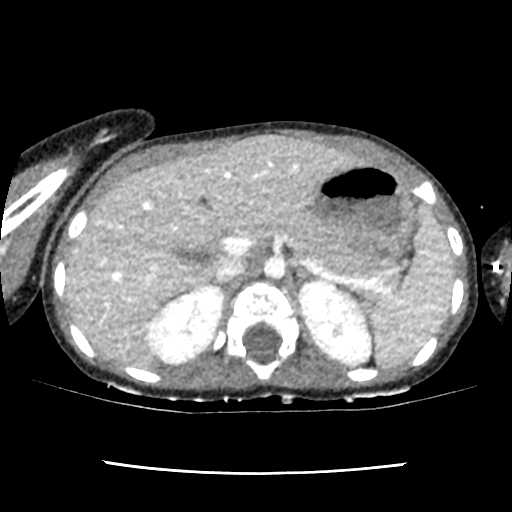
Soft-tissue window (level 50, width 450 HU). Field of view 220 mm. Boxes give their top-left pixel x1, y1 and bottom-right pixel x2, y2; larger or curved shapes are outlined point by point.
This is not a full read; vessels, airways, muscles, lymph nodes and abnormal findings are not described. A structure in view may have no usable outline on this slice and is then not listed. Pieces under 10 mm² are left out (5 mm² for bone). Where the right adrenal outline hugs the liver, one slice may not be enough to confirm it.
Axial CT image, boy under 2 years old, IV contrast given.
Anatomy:
- Liver: outline [260, 135, 282, 135, 320, 144, 357, 156, 364, 162, 325, 176, 296, 209, 283, 217, 200, 244, 173, 243, 169, 251, 174, 256, 205, 268, 209, 276, 206, 282, 170, 298, 149, 319, 144, 341, 156, 366, 133, 367, 96, 351, 68, 305, 66, 267, 74, 243, 99, 201, 116, 184, 142, 168]; 55.1 cm²
- Right kidney: outline [203, 285, 218, 286, 226, 294, 221, 321, 213, 339, 203, 351, 184, 363, 171, 365, 158, 360, 151, 353, 147, 343, 147, 331, 151, 321, 170, 301]; 8.2 cm²
- Gallbladder: x1=170 y1=243 x2=224 y2=269; 1.8 cm²
- Spinal canal: x1=242 y1=323 x2=282 y2=360
- Pancreas: outline [291, 214, 298, 222, 313, 227, 367, 260, 372, 262, 394, 260, 396, 263, 369, 278, 352, 277, 318, 264, 287, 233, 276, 231, 268, 235, 262, 235, 258, 232, 257, 228, 259, 226]; 5.4 cm²
- Stomach: outline [372, 163, 390, 169, 402, 179, 409, 190, 414, 210, 407, 240, 392, 256, 382, 261, 360, 254, 347, 233, 304, 223, 296, 215, 328, 176, 355, 165]; 13.9 cm²
- Left adrenal gland: x1=298 y1=266 x2=310 y2=281
- Left kidney: outline [314, 280, 327, 280, 336, 284, 351, 294, 359, 304, 372, 340, 371, 355, 367, 361, 355, 367, 347, 366, 325, 352, 310, 334, 298, 296, 302, 285]; 8.2 cm²
- Small intestine: outline [316, 227, 346, 234, 354, 250, 326, 235]
- Spleen: outline [423, 202, 429, 204, 453, 256, 455, 272, 449, 311, 442, 326, 409, 359, 392, 369, 378, 369, 374, 335, 361, 300, 370, 296, 387, 297, 406, 286, 415, 256, 413, 239, 420, 228, 418, 208]; 14.3 cm²
- Bones: outline [64, 168, 67, 174, 54, 192, 36, 210, 3, 236, 2, 227, 5, 210, 46, 176, 52, 172] with a hole [38, 192, 39, 195, 35, 200, 20, 213, 11, 218, 8, 217, 8, 215, 14, 209, 29, 197]; x1=54 y1=262 x2=65 y2=296; x1=68 y1=212 x2=87 y2=238; x1=70 y1=325 x2=94 y2=357; x1=125 y1=367 x2=159 y2=382; outline [258, 282, 271, 285, 280, 291, 285, 290, 284, 295, 288, 298, 294, 311, 289, 317, 295, 318, 298, 334, 294, 350, 284, 358, 279, 354, 282, 336, 264, 320, 248, 326, 243, 332, 241, 337, 242, 345, 245, 348, 243, 357, 228, 353, 227, 334, 220, 347, 217, 349, 213, 347, 218, 332, 225, 333, 227, 330, 228, 320, 233, 314, 233, 301, 245, 288]; x1=246 y1=360 x2=279 y2=379; x1=347 y1=368 x2=377 y2=381; x1=412 y1=337 x2=436 y2=365; x1=413 y1=181 x2=435 y2=203; x1=447 y1=227 x2=462 y2=255; x1=451 y1=279 x2=463 y2=313
- Skin surface: outline [122, 108, 144, 112, 166, 132, 187, 133, 254, 122, 303, 120, 354, 128, 382, 138, 406, 152, 437, 179, 474, 234, 484, 237, 510, 230, 511, 282, 507, 297, 510, 301, 478, 313, 453, 352, 432, 375, 418, 385, 389, 397, 351, 397, 338, 403, 295, 397, 282, 401, 259, 398, 220, 403, 178, 403, 137, 397, 99, 383, 66, 354, 38, 311, 12, 311, 1, 303, 4, 299, 0, 276, 0, 227, 4, 208, 1, 203, 22, 157, 37, 142, 67, 126]